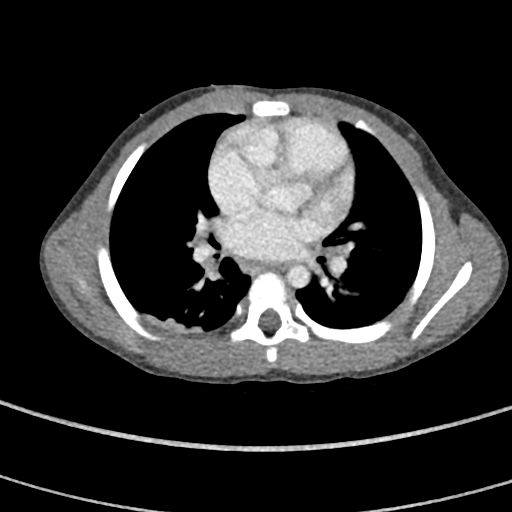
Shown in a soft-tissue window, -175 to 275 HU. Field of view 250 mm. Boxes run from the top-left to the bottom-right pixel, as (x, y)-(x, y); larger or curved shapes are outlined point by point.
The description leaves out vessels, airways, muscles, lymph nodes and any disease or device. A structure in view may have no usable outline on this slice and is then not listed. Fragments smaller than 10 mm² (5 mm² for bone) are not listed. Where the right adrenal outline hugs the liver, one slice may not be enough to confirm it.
Transverse CT slice, male, 4 years old, contrast given.
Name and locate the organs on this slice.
| Structure | Location |
|---|---|
| Spinal canal | (258, 310)-(281, 332) |
| Right lung | outline (212, 114) (228, 114) (240, 119) (223, 128) (213, 142) (205, 168) (205, 182) (216, 212) (208, 215) (198, 203) (195, 205) (193, 234) (184, 243) (201, 274) (180, 293) (191, 290) (200, 294) (207, 282) (218, 286) (225, 283) (228, 288) (230, 283) (220, 267) (224, 259) (229, 259) (239, 273) (249, 279) (249, 284) (235, 303) (233, 312) (220, 325) (206, 328) (199, 322) (187, 323) (173, 315) (159, 317) (139, 309) (128, 298) (114, 270) (110, 231) (122, 189) (140, 159) (177, 126) |
| Left lung | outline (343, 124) (375, 139) (403, 175) (417, 203) (421, 248) (415, 276) (394, 307) (368, 323) (335, 327) (313, 319) (298, 298) (298, 292) (315, 283) (332, 306) (340, 304) (349, 314) (350, 307) (336, 294) (342, 298) (358, 298) (365, 293) (351, 289) (343, 279) (350, 267) (352, 252) (358, 247) (372, 252) (383, 250) (378, 245) (361, 245) (357, 241) (354, 235) (357, 232) (370, 230) (365, 219) (348, 221) (360, 194) (360, 177) (354, 151) (341, 129) |
| Heart | outline (294, 117) (324, 124) (341, 137) (353, 166) (351, 201) (341, 221) (300, 254) (290, 259) (260, 258) (233, 236) (210, 191) (209, 166) (218, 142) (232, 130) (254, 122) |
| Esophagus | (257, 260)-(288, 269) |
| Bones | outline (102, 248) (107, 253) (111, 268) (121, 291) (137, 315) (137, 323) (145, 332) (154, 337) (155, 339) (140, 334) (127, 324) (112, 303) (104, 287) (99, 269) (98, 254); outline (142, 145) (143, 150) (141, 154) (123, 183) (114, 203) (111, 207) (109, 207) (111, 189) (118, 172) (130, 155) (138, 147); outline (267, 273) (274, 274) (283, 283) (285, 292) (283, 302) (289, 308) (293, 321) (305, 327) (308, 336) (307, 340) (300, 341) (295, 338) (285, 338) (277, 343) (266, 345) (252, 339) (232, 339) (232, 333) (238, 330) (248, 318) (251, 303) (249, 296) (254, 281) (260, 275) with a hole (268, 307) (272, 307) (277, 311) (282, 321) (281, 327) (271, 339) (265, 338) (257, 326) (260, 314); (253, 101)-(288, 117); (266, 348)-(276, 361); outline (298, 304) (301, 306) (304, 313) (312, 321) (325, 328) (334, 330) (349, 330) (372, 326) (382, 322) (389, 324) (389, 328) (376, 339) (368, 342) (353, 343) (334, 339) (327, 339) (316, 334) (310, 326) (296, 315) (295, 309); (356, 120)-(371, 131); outline (419, 194) (423, 197) (427, 204) (433, 224) (434, 257) (429, 277) (421, 293) (414, 302) (412, 302) (411, 299) (413, 296) (414, 284) (418, 275) (422, 253) (422, 217) (420, 210); outline (467, 262) (471, 264) (471, 272) (468, 280) (434, 314) (420, 333) (415, 338) (413, 338) (412, 335) (416, 327) (437, 303) (438, 300) (448, 290) (458, 272) |
| Skin surface | outline (223, 84) (337, 90) (374, 102) (406, 121) (420, 135) (450, 178) (488, 219) (510, 253) (510, 278) (490, 309) (458, 339) (407, 367) (374, 377) (318, 384) (218, 385) (161, 377) (132, 365) (81, 333) (61, 313) (44, 283) (40, 250) (47, 231) (109, 146) (133, 121) (178, 93) |